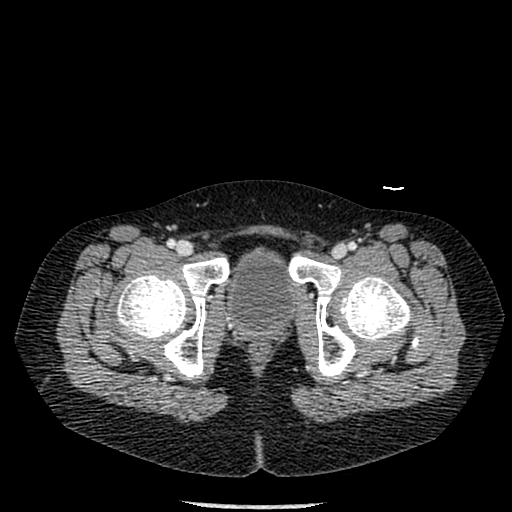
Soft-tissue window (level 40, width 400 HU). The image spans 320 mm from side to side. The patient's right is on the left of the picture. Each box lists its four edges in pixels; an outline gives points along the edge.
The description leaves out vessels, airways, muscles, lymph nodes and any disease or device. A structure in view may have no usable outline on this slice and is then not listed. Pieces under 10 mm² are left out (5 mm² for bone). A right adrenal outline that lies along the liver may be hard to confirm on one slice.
Pediatric CT, axial slice, 11 y, male, with intravenous contrast.
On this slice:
Upper right femur: outline (148, 275) (170, 281) (180, 290) (184, 299) (184, 314) (181, 322) (171, 332) (158, 337) (147, 337) (130, 331) (120, 323) (117, 316) (117, 305) (127, 285) (137, 278); area 13.1 cm². Bladder at outline (256, 252) (274, 254) (283, 262) (293, 291) (294, 306) (289, 323) (277, 334) (267, 338) (251, 337) (239, 332) (232, 325) (227, 310) (227, 295) (234, 271) (245, 256); area 18.4 cm². Rectum at left=248, top=342, right=269, bottom=364; area 1.4 cm². Upper left femur at outline (366, 279) (384, 281) (407, 305) (409, 310) (408, 323) (418, 339) (415, 346) (412, 346) (412, 338) (405, 329) (376, 338) (361, 337) (351, 330) (343, 314) (344, 301) (350, 289); area 12.6 cm². Remaining bones: left=116, top=290, right=122, bottom=298; outline (215, 258) (223, 258) (226, 261) (228, 274) (222, 282) (211, 283) (203, 295) (205, 301) (203, 308) (205, 319) (201, 336) (203, 368) (198, 375) (189, 377) (181, 372) (165, 355) (165, 346) (182, 332) (190, 329) (196, 320) (196, 307) (193, 294) (184, 277) (184, 267) (188, 264); outline (297, 256) (335, 266) (340, 271) (339, 280) (328, 295) (325, 321) (330, 327) (337, 327) (349, 338) (355, 351) (345, 367) (334, 375) (325, 375) (318, 367) (319, 341) (316, 312) (317, 301) (321, 294) (312, 281) (299, 282) (292, 278) (290, 263). Body surface (skin): outline (238, 180) (296, 182) (363, 206) (432, 216) (455, 228) (475, 249) (499, 297) (501, 326) (477, 383) (436, 436) (402, 453) (344, 471) (305, 477) (278, 477) (265, 473) (212, 477) (168, 469) (102, 445) (70, 429) (52, 410) (32, 379) (16, 342) (16, 327) (24, 300) (50, 249) (69, 230) (88, 220) (139, 210) (197, 188).